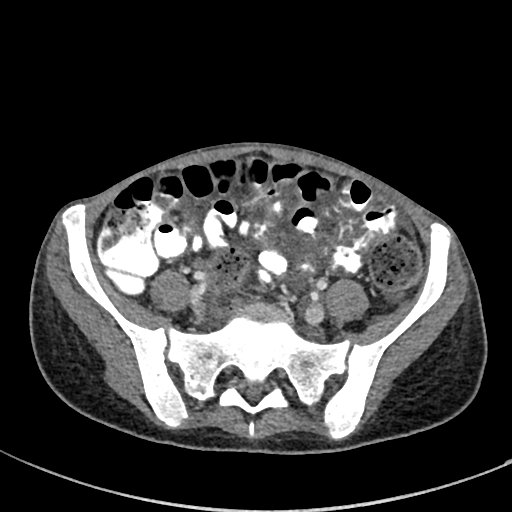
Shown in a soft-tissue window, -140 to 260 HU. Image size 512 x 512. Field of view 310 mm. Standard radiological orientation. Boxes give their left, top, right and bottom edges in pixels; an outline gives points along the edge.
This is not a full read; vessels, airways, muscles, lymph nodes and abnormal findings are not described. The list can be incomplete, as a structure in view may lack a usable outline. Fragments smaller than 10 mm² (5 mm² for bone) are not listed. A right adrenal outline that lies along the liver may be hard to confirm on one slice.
CT, axial slice, girl aged 15, with contrast.
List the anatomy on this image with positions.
Large intestine: outline (121, 188) (128, 189) (133, 199) (153, 218) (155, 224) (151, 242) (159, 266) (147, 279) (142, 292) (135, 295) (127, 295) (113, 284) (96, 248) (100, 226) (112, 196); outline (227, 247) (242, 247) (248, 250) (253, 257) (253, 261) (245, 277) (245, 281) (239, 289) (229, 293) (218, 293) (210, 287) (206, 265) (212, 253); outline (400, 226) (406, 227) (415, 239) (421, 259) (421, 270) (415, 284) (397, 291) (387, 292) (378, 288) (371, 280) (368, 258) (374, 243)
Small intestine: outline (246, 156) (320, 168) (336, 180) (337, 189) (348, 179) (357, 178) (386, 194) (407, 217) (369, 245) (358, 275) (320, 274) (301, 291) (257, 282) (254, 279) (257, 255) (248, 245) (227, 245) (186, 259) (162, 257) (153, 242) (156, 221) (127, 186) (141, 176) (176, 172) (189, 164)
Bones: outline (78, 204) (85, 207) (84, 230) (90, 262) (108, 299) (128, 321) (150, 330) (164, 330) (166, 344) (163, 354) (167, 374) (187, 414) (175, 426) (160, 419) (146, 397) (130, 337) (117, 320) (82, 287) (71, 269) (68, 236) (62, 215); outline (241, 317) (263, 324) (285, 322) (299, 337) (315, 344) (338, 344) (347, 340) (345, 368) (341, 373) (331, 373) (323, 381) (321, 392) (313, 396) (317, 399) (308, 404) (300, 399) (282, 367) (275, 367) (261, 380) (251, 380) (237, 365) (230, 363) (215, 376) (213, 395) (198, 399) (188, 392) (180, 365) (168, 357) (171, 345) (169, 330) (209, 334); outline (229, 388) (233, 388) (251, 407) (255, 407) (275, 389) (280, 390) (287, 404) (282, 407) (268, 406) (254, 413) (246, 411) (238, 405) (221, 405) (220, 397); left=249, top=423, right=253, bottom=434; outline (434, 223) (442, 225) (449, 232) (446, 279) (442, 292) (383, 351) (359, 421) (348, 434) (335, 438) (325, 421) (325, 410) (347, 380) (348, 359) (353, 347) (355, 344) (369, 345) (385, 337) (417, 303) (428, 274) (431, 226)
Skin surface: outline (239, 142) (294, 146) (345, 162) (429, 210) (454, 232) (475, 277) (487, 338) (481, 384) (461, 412) (440, 425) (413, 435) (337, 453) (274, 455) (199, 451) (147, 441) (103, 425) (73, 409) (52, 390) (34, 356) (28, 307) (38, 252) (55, 216) (69, 203) (110, 189) (114, 183) (147, 166) (152, 167) (197, 149)